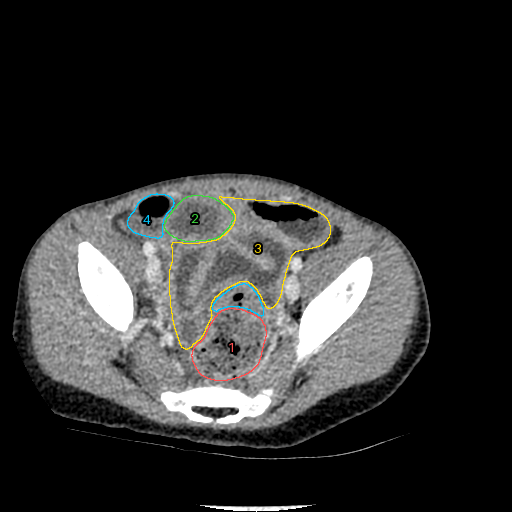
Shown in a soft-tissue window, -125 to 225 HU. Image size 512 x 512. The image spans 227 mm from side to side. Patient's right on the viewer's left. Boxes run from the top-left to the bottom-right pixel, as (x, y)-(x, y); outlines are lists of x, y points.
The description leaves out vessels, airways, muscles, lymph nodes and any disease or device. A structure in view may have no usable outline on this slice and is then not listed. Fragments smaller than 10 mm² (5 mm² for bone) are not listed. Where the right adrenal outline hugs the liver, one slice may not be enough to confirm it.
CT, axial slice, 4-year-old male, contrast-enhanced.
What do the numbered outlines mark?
1: rectum
2: bladder
3: small bowel
4: large bowel
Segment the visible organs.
[{"structure": "small bowel", "location": ["outline (219, 196) (308, 206) (327, 218) (330, 234) (321, 245) (296, 251) (291, 256) (280, 297) (273, 307) (267, 308) (257, 290) (247, 281) (240, 281) (222, 291) (211, 303) (212, 315) (203, 335) (185, 349) (179, 343) (170, 307) (171, 244) (205, 242) (223, 235) (233, 224) (235, 215)"]},
{"structure": "large bowel", "location": ["outline (156, 193) (168, 195) (173, 199) (174, 202) (173, 206) (163, 220) (162, 236) (156, 238) (133, 232) (127, 225) (128, 217) (141, 199) (150, 194)", "outline (242, 283) (248, 284) (253, 288) (258, 295) (263, 307) (263, 315) (258, 315) (249, 309) (238, 306) (228, 306) (221, 308) (217, 311) (212, 309) (212, 305) (218, 297) (230, 288)"]},
{"structure": "bladder", "location": ["outline (191, 195) (215, 198) (231, 211) (233, 220) (220, 236) (208, 240) (184, 241) (173, 237) (165, 230) (164, 223) (166, 218) (183, 198)"]},
{"structure": "rectum", "location": ["outline (227, 308) (242, 309) (259, 317) (265, 325) (266, 336) (259, 362) (251, 371) (232, 379) (214, 380) (198, 372) (191, 354) (217, 313)"]},
{"structure": "bone", "location": ["outline (84, 241) (91, 244) (116, 268) (129, 287) (133, 298) (133, 314) (125, 331) (116, 329) (104, 320) (92, 307) (82, 291) (78, 274) (78, 245)", "outline (212, 386) (238, 390) (250, 398) (261, 394) (263, 390) (270, 389) (272, 392) (269, 396) (269, 404) (260, 414) (244, 416) (239, 421) (233, 423) (219, 423) (217, 420) (236, 414) (239, 411) (237, 407) (193, 405) (191, 407) (193, 412) (211, 418) (209, 422) (200, 422) (191, 420) (180, 411) (168, 409) (161, 399) (162, 393) (167, 391) (180, 393) (198, 387)", "outline (364, 256) (368, 257) (372, 264) (372, 274) (362, 300) (353, 313) (320, 344) (316, 351) (312, 351) (299, 360) (296, 351) (299, 343) (299, 325) (304, 310) (353, 262)"]},
{"structure": "body surface (skin)", "location": ["outline (210, 173) (254, 174) (295, 184) (373, 220) (393, 233) (406, 247) (425, 288) (429, 336) (414, 369) (386, 400) (308, 441) (283, 449) (218, 447) (108, 428) (65, 417) (49, 404) (30, 375) (14, 334) (20, 274) (35, 241) (57, 218) (83, 204) (183, 176)"]}]